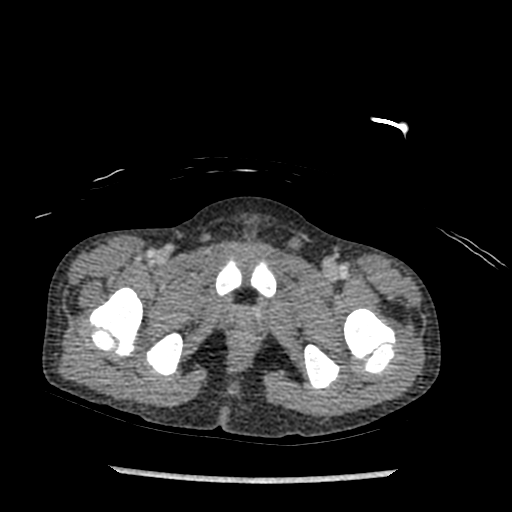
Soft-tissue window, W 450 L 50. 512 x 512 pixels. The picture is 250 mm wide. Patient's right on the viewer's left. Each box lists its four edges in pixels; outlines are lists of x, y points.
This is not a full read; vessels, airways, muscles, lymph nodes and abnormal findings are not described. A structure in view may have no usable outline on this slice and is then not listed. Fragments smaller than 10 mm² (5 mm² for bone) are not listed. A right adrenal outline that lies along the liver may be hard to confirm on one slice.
Axial CT, 6-year-old boy, with intravenous and oral contrast.
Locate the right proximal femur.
Outline (123, 287) (133, 290) (142, 306) (141, 319) (133, 339) (133, 351) (125, 356) (102, 351) (93, 343) (91, 335) (95, 328) (89, 319) (90, 314) (94, 310) (107, 302) (117, 290).
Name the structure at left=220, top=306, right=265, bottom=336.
Prostate.
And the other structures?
- Rectum: left=228, top=339, right=255, bottom=363
- Left proximal femur: left=344, top=309, right=395, bottom=372
- Other bones: left=147, top=333, right=182, bottom=375; left=215, top=261, right=241, bottom=294; left=251, top=262, right=276, bottom=296; left=304, top=344, right=339, bottom=388
- Skin surface: outline (238, 196) (256, 196) (284, 204) (335, 236) (398, 258) (421, 279) (435, 308) (441, 344) (439, 369) (422, 395) (372, 423) (340, 433) (317, 437) (249, 437) (159, 425) (86, 401) (50, 382) (42, 363) (48, 292) (58, 265) (77, 244) (104, 232) (156, 229) (177, 224) (211, 204)